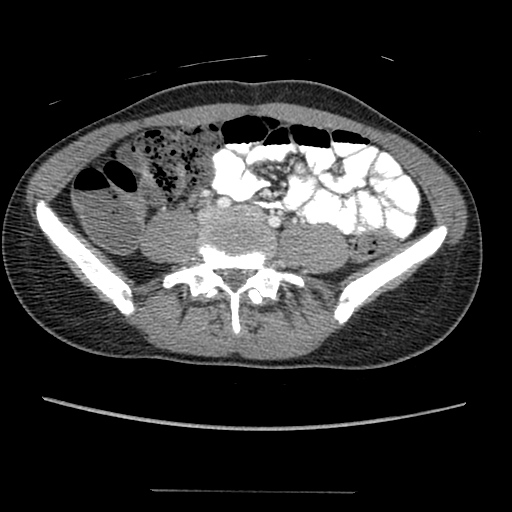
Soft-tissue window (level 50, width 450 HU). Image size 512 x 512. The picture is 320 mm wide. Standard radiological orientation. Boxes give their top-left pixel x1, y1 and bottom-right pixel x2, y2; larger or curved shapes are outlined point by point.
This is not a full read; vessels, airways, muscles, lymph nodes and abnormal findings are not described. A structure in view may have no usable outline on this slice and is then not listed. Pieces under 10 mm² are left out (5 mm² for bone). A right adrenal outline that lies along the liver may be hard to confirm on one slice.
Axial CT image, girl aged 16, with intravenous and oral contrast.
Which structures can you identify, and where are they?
[{"structure": "small bowel", "location": ["outline [251, 112, 285, 122, 351, 130, 388, 151, 413, 181, 419, 194, 417, 220, 410, 235, 402, 238, 390, 229, 375, 227, 347, 236, 331, 225, 313, 224, 289, 211, 265, 209, 253, 201, 240, 202, 215, 191, 211, 186, 213, 160, 224, 143, 222, 123]"]},
{"structure": "large bowel", "location": ["outline [207, 121, 219, 123, 221, 140, 210, 158, 211, 179, 208, 184, 190, 195, 180, 196, 170, 205, 150, 205, 139, 242, 129, 253, 117, 255, 95, 245, 83, 230, 72, 206, 71, 184, 79, 169, 119, 140, 144, 128]", "x1=348 y1=229 x2=399 y2=263"]},
{"structure": "bone", "location": ["outline [40, 201, 70, 233, 128, 286, 130, 295, 124, 290, 123, 297, 128, 299, 133, 306, 133, 310, 130, 313, 123, 313, 109, 297, 86, 277, 81, 268, 42, 229, 36, 214, 36, 208]", "outline [204, 244, 209, 244, 230, 256, 253, 251, 262, 252, 265, 255, 262, 264, 265, 268, 271, 268, 282, 274, 299, 276, 303, 285, 281, 279, 275, 298, 263, 296, 260, 303, 254, 303, 249, 297, 250, 288, 241, 292, 238, 302, 240, 329, 236, 333, 231, 323, 230, 295, 220, 286, 214, 287, 216, 293, 210, 297, 202, 293, 192, 295, 190, 287, 183, 282, 175, 283, 170, 287, 164, 286, 166, 276, 205, 262, 199, 252] with a hole [231, 267, 258, 271, 234, 293, 212, 271, 215, 268]", "outline [440, 226, 446, 228, 446, 234, 440, 245, 431, 254, 381, 285, 356, 306, 345, 321, 340, 323, 334, 317, 342, 292, 351, 282, 401, 253]"]},
{"structure": "body surface (skin)", "location": ["outline [201, 80, 307, 80, 332, 86, 361, 100, 418, 137, 456, 170, 467, 185, 477, 209, 482, 261, 473, 299, 445, 337, 411, 359, 375, 369, 265, 369, 101, 356, 58, 339, 26, 311, 1, 265, 0, 247, 1, 218, 25, 171, 47, 149, 77, 130, 155, 92]"]}]